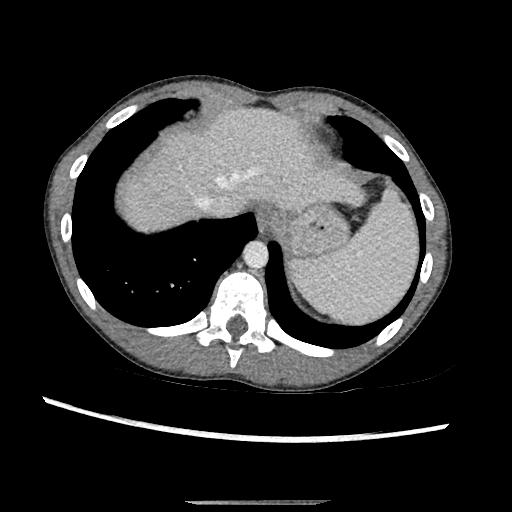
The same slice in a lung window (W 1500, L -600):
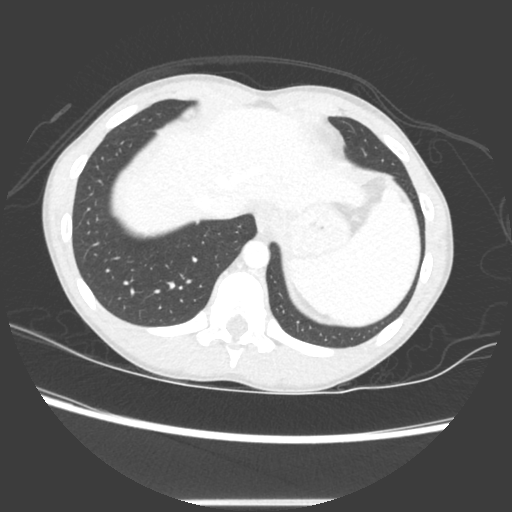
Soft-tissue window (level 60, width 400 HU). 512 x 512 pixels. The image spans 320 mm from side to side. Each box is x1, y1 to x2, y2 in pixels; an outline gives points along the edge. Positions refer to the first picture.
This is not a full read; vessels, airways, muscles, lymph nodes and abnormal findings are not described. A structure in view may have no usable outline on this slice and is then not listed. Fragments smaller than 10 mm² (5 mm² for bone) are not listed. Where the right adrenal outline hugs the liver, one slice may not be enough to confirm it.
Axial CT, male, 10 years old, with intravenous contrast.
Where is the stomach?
Outline [315, 203, 327, 203, 335, 207, 349, 225, 349, 236, 343, 244, 337, 247, 304, 257, 289, 258, 286, 247, 279, 235, 285, 225, 285, 216, 288, 214, 296, 215].
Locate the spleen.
Outline [385, 189, 395, 190, 411, 213, 417, 243, 413, 277, 404, 294, 386, 313, 366, 323, 345, 324, 319, 312, 304, 297, 291, 277, 288, 263, 293, 259, 326, 254, 347, 244, 366, 222, 374, 206, 383, 199].
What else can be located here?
- Right lung: outline [169, 98, 196, 103, 157, 129, 155, 136, 117, 176, 111, 193, 113, 215, 130, 232, 139, 236, 155, 236, 190, 222, 226, 220, 243, 214, 253, 216, 257, 232, 219, 274, 202, 309, 182, 323, 147, 327, 111, 313, 82, 278, 72, 248, 72, 207, 78, 177, 104, 137, 141, 110]
- Liver: outline [226, 108, 267, 109, 300, 122, 299, 138, 319, 154, 317, 165, 357, 184, 364, 192, 365, 200, 356, 207, 333, 200, 315, 201, 295, 212, 269, 201, 251, 200, 232, 217, 195, 217, 147, 232, 128, 223, 118, 207, 120, 186, 126, 175, 143, 164, 165, 136, 174, 131, 202, 132]
- Vertebral canal: outline [234, 315, 240, 315, 244, 317, 247, 322, 246, 330, 240, 335, 234, 335, 230, 333, 226, 327, 227, 321, 230, 317]
- Esophagus: outline [262, 207, 278, 209, 283, 214, 284, 222, 282, 229, 279, 233, 274, 236, 263, 236, 260, 234, 258, 230, 256, 213]
- Left lung: outline [272, 242, 279, 247, 281, 269, 293, 305, 308, 318, 320, 324, 352, 328, 367, 326, 387, 316, 404, 299, 411, 286, 413, 286, 412, 295, 398, 317, 358, 345, 325, 347, 303, 341, 287, 333, 270, 310, 266, 267, 270, 259, 269, 245]; outline [333, 116, 346, 116, 360, 122, 401, 161, 417, 193, 419, 207, 425, 223, 423, 251, 421, 250, 418, 220, 408, 196, 388, 173, 363, 169, 345, 157, 344, 139, 329, 120]
- Bone: outline [65, 214, 68, 214, 71, 220, 71, 234, 66, 241, 62, 238, 60, 229, 61, 220]; x1=70 y1=155 x2=86 y2=178; outline [79, 279, 87, 286, 93, 296, 95, 302, 95, 307, 93, 309, 87, 304, 79, 292, 77, 286, 77, 281]; outline [130, 106, 135, 106, 135, 110, 128, 117, 112, 127, 106, 126, 108, 120, 114, 114]; outline [236, 272, 253, 277, 261, 286, 263, 308, 266, 314, 263, 333, 274, 345, 269, 351, 260, 352, 251, 342, 245, 344, 239, 342, 240, 337, 248, 329, 246, 319, 239, 313, 231, 316, 226, 322, 225, 327, 231, 336, 228, 342, 215, 338, 207, 345, 203, 345, 197, 335, 200, 329, 176, 336, 159, 336, 148, 330, 184, 324, 201, 312, 205, 314, 207, 321, 202, 329, 207, 330, 210, 327, 211, 307, 219, 285, 230, 274]; x1=228 y1=349 x2=241 y2=367; outline [270, 320, 273, 320, 286, 334, 292, 338, 314, 346, 327, 348, 332, 351, 331, 355, 324, 357, 309, 356, 268, 335, 267, 330, 268, 323]; outline [398, 319, 401, 319, 402, 321, 399, 329, 387, 341, 378, 345, 377, 337, 379, 334, 387, 326]; outline [385, 136, 393, 138, 402, 145, 409, 157, 406, 161, 399, 157, 389, 147, 385, 141]; outline [421, 194, 424, 194, 429, 198, 434, 208, 433, 217, 430, 220, 425, 216, 422, 210, 420, 202]; outline [428, 253, 431, 255, 432, 258, 432, 268, 429, 277, 425, 282, 423, 282, 421, 280, 420, 272, 424, 259]
- Body surface (skin): outline [193, 74, 224, 78, 256, 90, 317, 86, 354, 96, 380, 112, 401, 132, 436, 184, 447, 208, 451, 231, 451, 261, 446, 280, 410, 334, 390, 353, 353, 378, 318, 391, 276, 393, 233, 381, 194, 381, 159, 375, 134, 364, 110, 345, 81, 315, 66, 293, 50, 253, 43, 219, 46, 188, 54, 166, 76, 140, 131, 92, 159, 80]